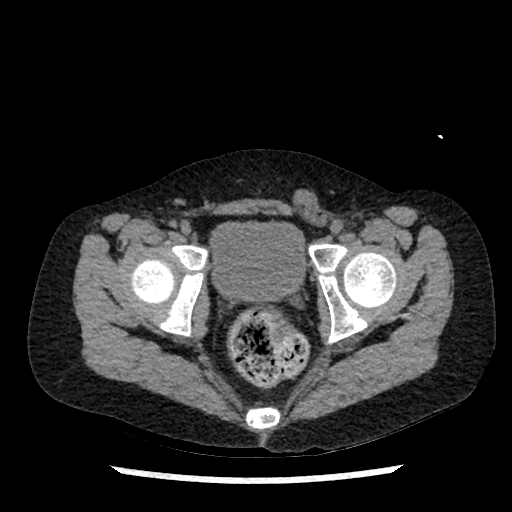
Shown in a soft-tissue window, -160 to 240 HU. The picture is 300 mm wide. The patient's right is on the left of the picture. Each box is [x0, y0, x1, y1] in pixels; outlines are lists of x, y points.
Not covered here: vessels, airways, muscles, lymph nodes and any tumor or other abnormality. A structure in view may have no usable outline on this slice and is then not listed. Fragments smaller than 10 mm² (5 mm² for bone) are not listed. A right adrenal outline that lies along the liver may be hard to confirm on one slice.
CT, axial slice, boy aged 10.
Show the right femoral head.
At [132, 259, 173, 302].
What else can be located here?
Urinary bladder: outline 226,222 286,222 299,229 304,239 306,264 300,287 285,297 267,301 223,295 211,280 209,240 212,231
Rectum: outline 251,307 269,307 278,311 307,339 309,345 308,359 303,368 269,388 259,387 244,378 228,352 227,336 231,326 242,312
Gonad (testis): [293, 189, 316, 206]
Left femoral head: [344, 253, 396, 307]
Other bones: outline 196,274 201,274 202,279 199,291 191,309 189,319 189,335 174,333 162,329 160,325 170,316 169,312 178,296 184,278 187,275 192,276; [172, 246, 207, 269]; [246, 408, 279, 428]; [309, 244, 346, 272]; outline 320,276 333,276 335,278 338,291 342,297 348,305 357,312 357,316 367,324 364,328 335,341 329,341 332,324 328,302 319,280
Outer skin contour: outline 259,148 309,154 390,190 437,192 467,213 481,235 489,260 495,305 495,338 483,371 460,403 409,427 353,447 273,453 258,449 207,447 157,435 65,405 41,387 28,356 28,321 44,255 61,222 84,206 151,184 193,162